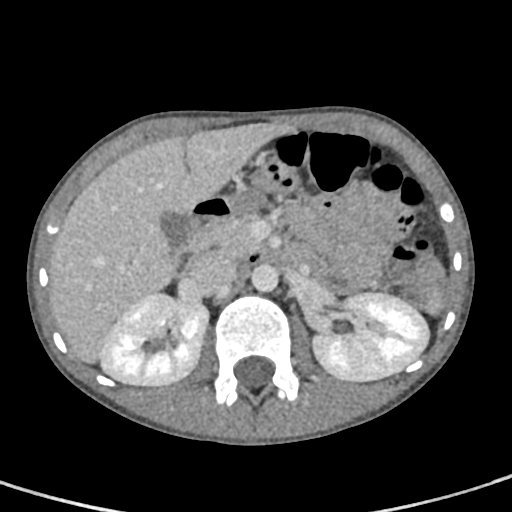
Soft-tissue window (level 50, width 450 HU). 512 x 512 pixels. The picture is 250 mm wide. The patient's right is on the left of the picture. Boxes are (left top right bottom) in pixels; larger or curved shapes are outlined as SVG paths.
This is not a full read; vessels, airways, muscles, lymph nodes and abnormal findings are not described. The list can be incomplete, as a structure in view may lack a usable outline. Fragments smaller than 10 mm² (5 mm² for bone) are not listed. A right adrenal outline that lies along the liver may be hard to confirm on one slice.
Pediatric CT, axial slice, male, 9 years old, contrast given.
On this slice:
Liver at outline M266 124L290 125L297 131L269 138L216 190L195 200L186 212L167 209L159 213V230L171 249L169 282L129 304L102 336L97 347L98 358L91 363L83 361L66 339L51 300L52 252L76 199L109 167L149 144L203 132Z. Right kidney: outline M156 294L207 310L208 319L197 363L188 375L174 383L157 386L123 383L102 368L100 346L125 311Z. Gallbladder: (160 211 189 247). The duodenum is at (172 246 196 279); (190 196 234 232); (240 250 265 266). Pancreas at outline M249 214H254L260 217L259 220H253L249 225V232L259 241V247L246 251L240 257L228 258L222 254L198 257V251L189 246V240L193 235L224 228Z. Stomach: outline M270 158L276 159L295 171L298 180L296 188L292 193L269 192L266 195L268 202L262 209L246 213L237 218L228 196L245 192L251 183L250 176Z. The vertebral canal is at (234 356 273 387). Small bowel: outline M357 180L366 181L381 194L396 193V199L402 206L417 212L411 232L394 241L382 260L381 272L388 286L385 291L360 290L341 296L314 281L310 276V266L303 261L296 268L274 266L267 261L262 241L265 239L275 249L282 246L284 238L276 232V226L286 206L296 204L300 194L310 197L336 194Z. Large bowel at outline M301 130L352 133L369 138L379 146L387 160L399 165L421 183L425 202L418 206L404 205L400 202L398 191H381L369 180L359 177L336 191L320 190L304 169L282 161L275 151V142L279 137L297 134Z; outline M412 236H421L428 240L446 272L447 296L445 304L442 290L436 283L429 287L422 309L397 294L386 279L383 267L388 253L397 242Z. Left kidney at outline M364 292L386 294L408 304L425 321L428 340L413 362L391 375L361 381L342 379L320 364L312 339L321 334L345 335L368 330L384 338L387 328L383 323L363 311L348 308L350 299Z. The spleen is at (425 285 442 315). Bone at (39 268 47 285); (47 225 57 233); (53 333 66 352); (97 375 114 385); outline M247 296L268 300L286 318L291 370L298 381L297 395L292 400L278 395L280 389L272 380L276 368L274 362L257 354L244 356L233 365V375L237 381L235 400L228 405L216 399L215 381L219 375L216 326L227 306Z; (406 360 421 371); (440 204 453 221); (444 312 454 329); (453 252 461 270). Body surface (skin): outline M321 106L362 108L400 124L437 161L459 198L473 249V291L461 335L438 371L406 400L369 421L321 437L272 445H233L164 433L108 409L67 379L47 354L34 326L28 302L26 269L32 232L42 206L79 157L116 128L153 113Z.